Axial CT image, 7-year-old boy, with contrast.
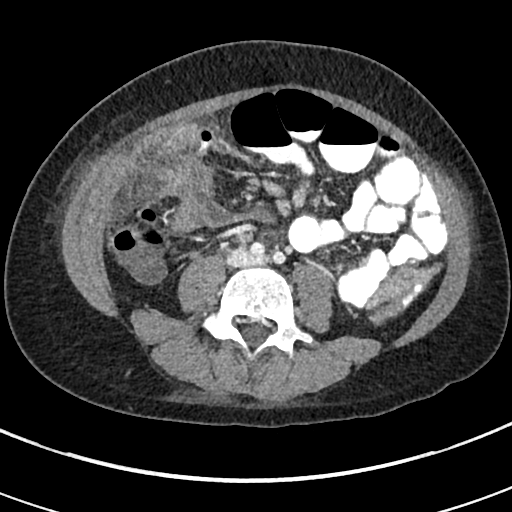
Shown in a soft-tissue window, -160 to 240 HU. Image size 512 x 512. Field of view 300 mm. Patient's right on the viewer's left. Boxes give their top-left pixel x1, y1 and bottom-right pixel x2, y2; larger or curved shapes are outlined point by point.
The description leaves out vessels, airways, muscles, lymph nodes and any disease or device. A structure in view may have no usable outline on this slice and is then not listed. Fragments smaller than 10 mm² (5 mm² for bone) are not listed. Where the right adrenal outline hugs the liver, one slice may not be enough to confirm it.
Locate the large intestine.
Outline [123, 216, 153, 224, 161, 228, 169, 239, 171, 249, 164, 259, 168, 272, 160, 283, 152, 286, 142, 285, 119, 266, 109, 254, 105, 244, 106, 228, 114, 220]; outline [388, 303, 396, 307, 398, 312, 397, 315, 382, 325, 373, 327, 367, 319, 369, 314, 375, 309]; about 13.3 cm² on this slice.
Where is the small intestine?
Outline [282, 87, 295, 87, 322, 96, 377, 126, 408, 151, 429, 180, 443, 212, 447, 252, 438, 273, 402, 313, 391, 300, 367, 310, 344, 303, 337, 296, 336, 286, 340, 275, 364, 259, 373, 247, 386, 253, 390, 251, 409, 225, 413, 199, 406, 206, 403, 223, 389, 234, 355, 232, 309, 253, 298, 251, 287, 236, 288, 227, 298, 216, 308, 215, 315, 219, 341, 216, 351, 206, 357, 185, 365, 178, 372, 179, 387, 161, 381, 154, 374, 153, 360, 171, 347, 173, 331, 168, 324, 161, 316, 139, 299, 141, 315, 167, 315, 174, 308, 176, 290, 164, 268, 161, 253, 166, 207, 149, 201, 158, 213, 174, 215, 201, 227, 210, 240, 212, 264, 200, 275, 214, 275, 225, 244, 219, 216, 228, 173, 235, 154, 222, 114, 210, 116, 195, 127, 176, 174, 131, 246, 98]; about 113.5 cm² on this slice.
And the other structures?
Skeleton: outline [251, 268, 271, 270, 285, 281, 291, 296, 293, 322, 310, 338, 308, 341, 296, 339, 290, 351, 275, 345, 262, 346, 277, 331, 278, 324, 271, 318, 261, 319, 241, 313, 234, 315, 231, 323, 244, 344, 231, 338, 215, 337, 206, 327, 206, 320, 219, 312, 222, 295, 230, 279, 237, 273]
Outer skin contour: outline [242, 40, 281, 40, 331, 46, 373, 59, 412, 84, 462, 141, 489, 190, 510, 252, 510, 324, 494, 354, 476, 372, 435, 395, 378, 417, 264, 428, 159, 421, 103, 409, 61, 389, 25, 357, 14, 339, 2, 305, 1, 269, 18, 209, 43, 161, 87, 111, 128, 81, 189, 52]